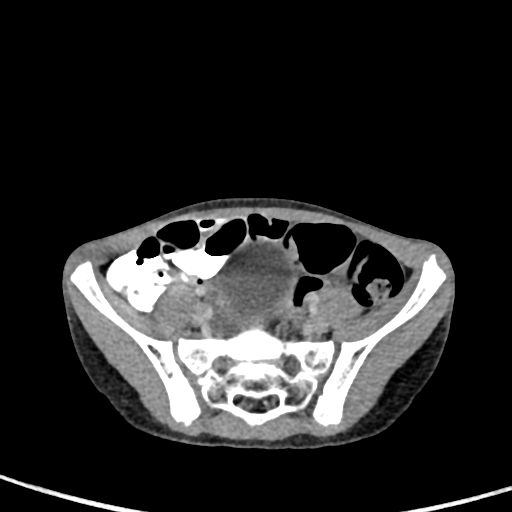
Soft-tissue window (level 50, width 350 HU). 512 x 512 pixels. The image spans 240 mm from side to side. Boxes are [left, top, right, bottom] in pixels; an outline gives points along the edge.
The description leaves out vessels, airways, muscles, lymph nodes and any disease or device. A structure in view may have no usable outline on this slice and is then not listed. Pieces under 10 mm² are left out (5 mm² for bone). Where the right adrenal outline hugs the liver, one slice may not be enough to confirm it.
Pediatric CT, axial slice, 7-year-old boy, with contrast.
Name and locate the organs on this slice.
| Label | Position |
|---|---|
| Large intestine | outline 148,235 156,236 159,239 160,254 167,265 176,272 182,272 187,280 174,280 168,283 153,308 146,312 134,307 126,297 116,291 106,280 106,274 109,266 117,258 130,251; outline 297,221 340,222 359,237 381,244 399,260 405,274 403,288 390,301 361,309 351,299 344,277 330,274 321,289 308,295 301,323 294,328 275,311 289,297 298,272 282,243 288,228 |
| Small intestine | outline 252,212 270,218 286,218 290,223 278,240 255,239 238,246 216,273 199,285 192,282 162,254 162,242 155,231 168,222 192,218 221,218 |
| Urinary bladder | outline 255,241 272,241 283,247 293,266 293,284 287,297 272,310 254,317 239,318 224,308 218,294 217,280 229,257 242,246 |
| Bones | outline 86,262 90,263 104,298 128,325 152,339 171,342 174,360 193,390 200,410 189,424 186,425 173,417 164,383 139,344 93,305 71,280 75,270; outline 255,329 275,338 284,348 288,343 331,341 333,353 326,369 313,376 316,386 302,409 287,411 252,425 230,411 206,404 198,380 208,370 194,373 180,358 178,341 181,338 227,341 with a hole 283,351 293,353 302,365 303,371 292,380 289,381 273,365 252,362 276,358 with a hole 224,354 241,361 229,372 216,374 209,367 215,357 with a hole 237,393 255,397 276,393 280,405 264,414 251,414 233,405 231,401; outline 432,255 445,275 443,281 415,314 384,335 368,352 347,391 339,422 324,425 317,421 313,413 340,355 342,343 362,340 393,319 411,297 420,279 423,265 |
| Skin surface | outline 225,198 277,198 304,202 348,220 425,240 445,254 454,277 453,310 445,347 424,387 388,428 360,441 318,449 263,450 190,445 136,429 116,412 90,381 76,354 66,319 62,278 69,257 80,246 97,238 171,216 196,204 |